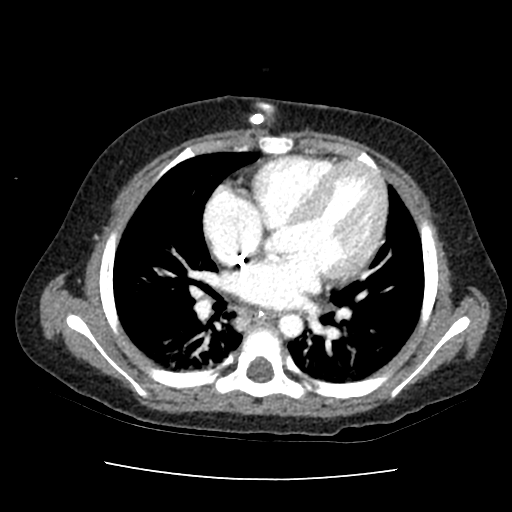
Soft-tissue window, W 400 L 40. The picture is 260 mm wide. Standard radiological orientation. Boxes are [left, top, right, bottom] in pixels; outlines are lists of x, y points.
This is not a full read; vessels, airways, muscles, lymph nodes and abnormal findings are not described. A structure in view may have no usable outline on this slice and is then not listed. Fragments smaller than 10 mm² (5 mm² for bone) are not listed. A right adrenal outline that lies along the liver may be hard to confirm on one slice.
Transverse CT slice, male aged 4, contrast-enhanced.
On this slice:
- Vertebral canal: [250, 361, 270, 381]
- Right lung: outline 241,152 250,152 256,158 227,174 209,194 201,212 203,241 215,270 201,269 201,260 195,268 191,267 171,243 168,247 160,246 184,268 181,275 187,279 185,289 193,300 191,311 199,330 181,347 165,351 162,355 146,351 130,337 116,306 114,263 122,237 143,200 167,172 197,156 with a hole 151,265 169,269 182,279 160,278 with a hole 174,334 174,340 166,346 159,346 159,340; [189, 341, 199, 350]; [210, 339, 220, 353]; [223, 332, 241, 349]
- Left lung: outline 317,342 320,343 323,351 322,354 331,360 335,356 334,349 336,346 342,348 347,353 346,361 340,359 335,360 336,365 342,372 342,376 340,378 338,378 336,375 332,375 329,377 323,371 321,373 316,372 316,360 309,355 309,352; outline 391,189 403,203 417,231 423,266 423,293 417,320 401,346 384,363 373,363 361,374 355,366 358,349 350,342 358,335 363,338 364,334 353,328 353,306 364,300 371,289 363,288 340,305 332,300 332,296 356,282 364,282 394,254 390,246 374,264 388,238
- Heart: outline 294,152 353,158 379,173 387,191 381,241 369,263 357,276 332,287 327,297 309,311 294,313 237,303 222,291 218,265 206,244 203,231 206,205 217,186 229,176 265,156
- Esophagus: [248, 309, 278, 325]
- Bone: outline 70,315 76,315 84,322 94,339 106,355 145,392 144,395 140,394 132,383 102,355 88,337 72,329 67,324 66,319; [99, 235, 116, 331]; [151, 370, 216, 387]; outline 187,148 191,150 193,155 182,159 160,174 165,167; outline 260,330 270,332 277,339 282,371 288,379 302,387 303,393 299,397 293,397 285,393 254,396 240,389 222,393 216,388 216,382 220,378 226,377 237,369 238,358 244,350 244,344 248,337 253,332 with a hole 257,355 262,355 271,362 274,376 268,382 255,383 245,374 248,364; [223, 356, 232, 364]; [260, 138, 291, 153]; [286, 357, 298, 371]; outline 382,377 384,377 385,379 376,388 361,396 337,398 334,396 323,395 317,391 320,386 317,383 318,382 324,382 329,384 345,384 361,382; [358, 153, 375, 168]; outline 464,316 469,320 467,326 463,330 446,340 436,350 426,364 397,393 392,395 392,392 395,388 408,378 421,365 451,326 457,320; [422, 225, 438, 320]
- Body surface (skin): outline 222,96 270,97 374,114 409,128 439,154 461,189 505,295 505,310 495,343 481,374 471,387 398,421 329,436 221,433 155,425 120,414 76,393 27,355 16,331 20,294 98,157 122,133 153,114